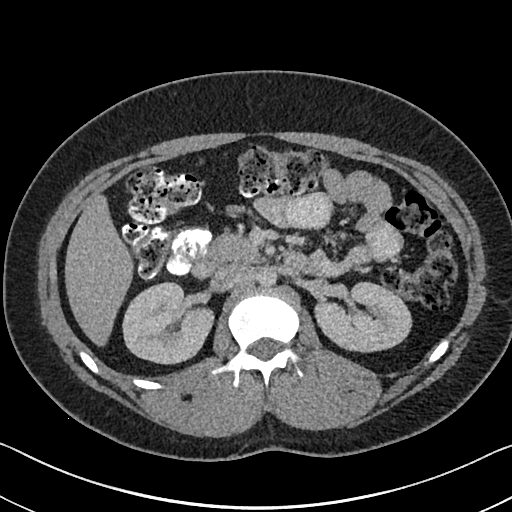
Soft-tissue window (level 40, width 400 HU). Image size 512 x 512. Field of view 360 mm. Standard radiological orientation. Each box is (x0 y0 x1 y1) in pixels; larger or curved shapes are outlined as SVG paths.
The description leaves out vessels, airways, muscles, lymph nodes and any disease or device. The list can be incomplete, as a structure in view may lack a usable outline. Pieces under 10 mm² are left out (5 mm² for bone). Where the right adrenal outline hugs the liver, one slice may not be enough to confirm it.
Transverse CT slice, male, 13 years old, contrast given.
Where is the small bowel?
Outline M329 168L336 169L343 178L353 171L365 170L386 183L395 202L385 210L382 218L403 238V247L396 257L387 261H369L337 277L309 275L306 273L310 266L309 256L316 249L321 248L331 260L339 262L352 247L364 241L356 225L366 214V206L361 201L337 202L333 205L330 222L315 229L278 227L254 208L253 201L261 197L300 196L323 190L322 175Z.
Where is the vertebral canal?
Outline M262 338L272 339L278 344V347L274 355L268 360L259 359L255 356L252 350L254 344L259 339Z.
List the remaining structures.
- Liver: outline M97 195L106 199L111 223L133 258L131 280L109 339L103 346L93 343L79 326L65 288L70 236L84 208Z
- Large bowel: outline M149 164H159L172 173L194 174L202 183L199 202L167 216L161 224L167 230L207 224L212 231L207 250L192 261L190 271L184 277H175L161 267L153 278H140L132 251L121 234V227L131 220L126 207L132 195L124 183L134 169Z; outline M250 144H259L270 151L282 152L313 148L325 153L329 158V164L321 173L320 185L315 191L302 194L284 193L277 196L262 193L246 198L238 189V157Z; outline M409 189L418 191L427 199L453 235L458 277L451 305L442 314H434L419 304L410 303L381 281V272L387 266L395 265L411 273L424 263L426 247L423 239L400 231L384 218L390 207L401 204Z
- Right kidney: outline M162 282H173L183 292L177 313L165 326L168 333L182 328V317L191 308L208 307L214 315L212 327L200 349L191 358L179 363L162 364L137 356L127 347L122 333L124 314L130 302L144 290Z
- Duodenum: outline M207 253H212L219 256L224 259L226 263L217 268L206 278L200 279L194 276L190 272V270L194 262Z; outline M286 250L297 251L304 254L308 260L307 269L303 272H300L293 268L291 258L287 255H283L284 251Z
- Pancreas: outline M222 233L237 234L247 238L258 250L260 254V260L258 262L228 263L223 257L210 249L214 239Z
- Left kidney: outline M358 282L381 286L406 304L411 313L412 324L406 338L400 344L380 351L352 352L337 346L320 329L314 315V307L323 302H335L351 316L370 313L362 303L350 295L351 288Z
- Bone: (81 352 97 371); (134 380 159 388); outline M260 295L277 298L290 306L297 315L298 326L294 335L286 342L262 336L248 344L244 351L264 362L285 350H289L295 358L288 357L283 367H275L270 372L267 383L259 369L241 367L238 372V382L235 385V372L232 369L213 372L226 367L241 350L228 321L234 308L246 298Z; (430 342 447 360)
- Body surface (skin): outline M238 70H291L335 76L374 86L414 104L468 147L488 172L510 209V346L474 393L429 429L377 449L339 457L264 451L225 461L170 459L132 449L83 425L48 396L20 360L1 311V264L17 209L44 163L71 134L125 98L182 78Z